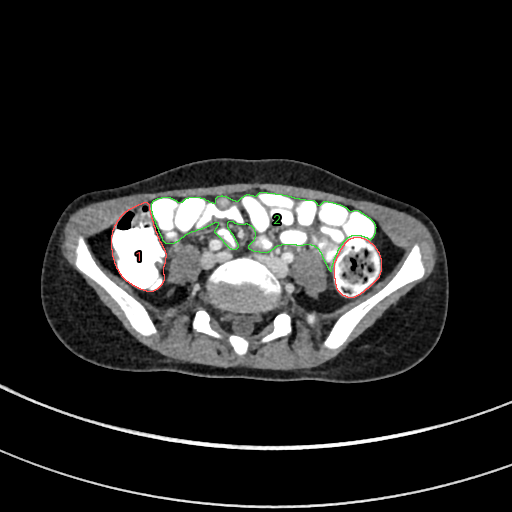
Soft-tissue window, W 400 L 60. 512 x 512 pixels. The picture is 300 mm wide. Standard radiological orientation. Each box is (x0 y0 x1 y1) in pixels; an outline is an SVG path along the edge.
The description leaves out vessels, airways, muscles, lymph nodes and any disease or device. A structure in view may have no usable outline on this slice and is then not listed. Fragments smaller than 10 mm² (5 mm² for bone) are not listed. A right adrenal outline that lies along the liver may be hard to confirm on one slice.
Pediatric CT, axial slice, 9-year-old girl, with contrast.
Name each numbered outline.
1: large bowel
2: small bowel
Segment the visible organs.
[{"structure": "small bowel", "location": ["outline M259 192L314 200L318 205L328 201L350 211L358 210L374 222L375 233L370 240L360 235L348 237L338 249L330 271L319 250L310 244H282L268 252L249 249L255 232L246 223H227L238 244L236 249L229 248L214 232L217 222L192 231L174 243H165L151 211L152 201L161 197H170L178 202L188 197H200L214 203L215 198L221 195L237 201L246 194L255 196Z"]},
{"structure": "large bowel", "location": ["outline M143 202L149 204L155 230L166 253L163 267L164 280L153 291L140 289L126 281L116 268L111 249L112 230L119 217L128 209Z", "(334 237 381 297)"]},
{"structure": "bone", "location": ["outline M80 238L83 240L89 254L99 269L143 307L155 329L154 333L144 335L136 330L130 323L120 305L111 295L76 265V250Z", "outline M200 310L204 311L209 316V326L213 331L218 334V337L195 329L193 326L194 319L196 313Z", "outline M241 258H248L265 266L279 284V291L265 293L262 288L251 282L245 281L239 284H233L221 280L214 282L210 279L213 273L221 265L228 261Z", "(229 336 247 354)", "outline M282 313L286 314L290 318V330L285 335L275 337L268 341H263L262 340L273 331V322L275 318Z", "outline M416 245L419 248L420 261L424 269L423 275L394 290L370 308L339 346L330 348L325 345V342L337 321L346 312L383 289L400 270Z"]},
{"structure": "body surface (skin)", "location": ["outline M215 158H279L304 162L421 211L441 238L449 286L443 329L429 353L411 368L392 377L361 383H337L311 379L269 381L202 377L170 371H123L86 361L67 348L46 318L40 292L46 247L64 210L89 192L123 186L177 166Z"]}]